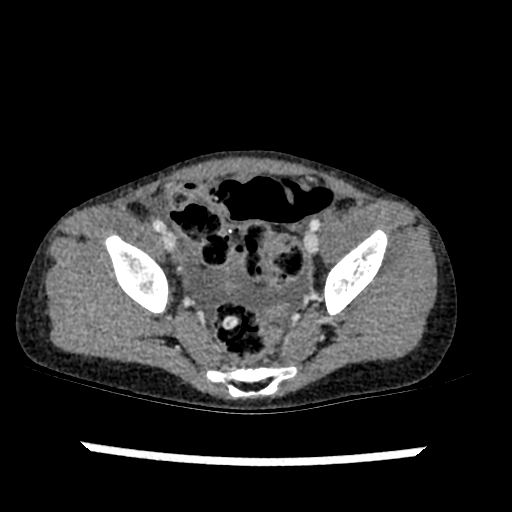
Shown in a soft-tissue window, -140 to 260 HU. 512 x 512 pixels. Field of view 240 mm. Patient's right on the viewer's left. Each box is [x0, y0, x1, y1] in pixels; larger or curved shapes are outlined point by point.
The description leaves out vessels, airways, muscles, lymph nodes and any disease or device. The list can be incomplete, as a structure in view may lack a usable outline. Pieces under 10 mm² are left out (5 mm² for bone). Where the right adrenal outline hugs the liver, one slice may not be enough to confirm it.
CT, axial slice, 6 y, female, IV contrast given.
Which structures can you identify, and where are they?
The large bowel is at outline 248,173 298,178 329,186 336,195 331,206 307,219 288,225 271,225 275,232 295,235 306,254 302,275 282,287 248,280 242,274 238,252 224,267 214,269 205,266 166,214 170,207 169,191 176,184 184,181 211,182; [259, 302, 290, 345]. The rectum is at outline 226,300 243,303 255,311 261,335 271,350 269,353 255,361 244,364 229,360 221,352 214,340 211,318 215,307. Bone: outline 111,236 116,236 139,249 161,269 167,282 167,300 161,311 150,311 129,296 121,287 106,246 106,240; outline 290,367 295,370 295,373 291,377 282,379 277,384 276,389 272,393 262,392 274,380 272,376 268,376 255,381 244,381 231,377 226,377 221,381 213,381 208,377 208,373 210,371 228,374 240,369; [229, 387, 243, 396]; outline 379,230 386,237 386,245 377,271 368,284 349,303 337,313 331,314 327,309 324,296 326,279 330,271 346,255. Body surface (skin): outline 230,150 281,152 342,170 405,199 430,221 449,257 457,304 451,341 430,374 413,384 377,393 279,409 223,410 149,397 79,379 44,367 29,357 16,330 17,305 32,259 52,226 74,207 106,191 189,158.